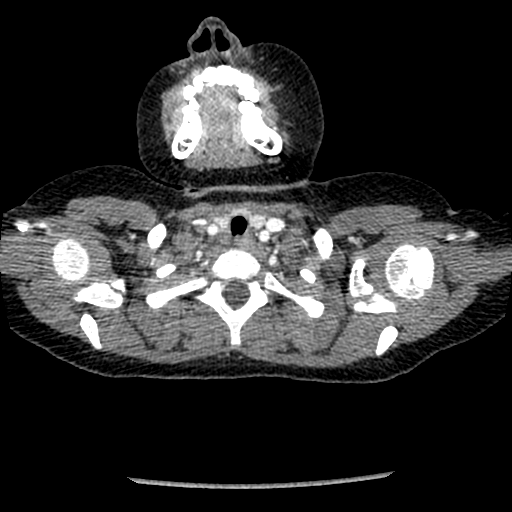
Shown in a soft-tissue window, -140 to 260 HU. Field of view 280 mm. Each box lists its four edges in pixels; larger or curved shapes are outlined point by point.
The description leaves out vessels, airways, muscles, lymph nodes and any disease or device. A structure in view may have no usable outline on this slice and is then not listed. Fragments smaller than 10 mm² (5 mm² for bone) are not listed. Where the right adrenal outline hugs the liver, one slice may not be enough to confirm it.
CT, axial slice, 5 y, boy, IV and oral contrast given.
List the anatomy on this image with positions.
Spinal canal: left=224, top=281, right=248, bottom=307. The esophagus is at left=236, top=235, right=255, bottom=248. The bones are at left=52, top=239, right=88, bottom=280; outline (104, 280) (104, 282) (109, 286) (111, 290) (120, 294) (122, 297) (122, 301) (117, 307) (103, 308) (87, 301) (77, 301) (74, 299) (77, 296) (78, 292) (83, 288) (87, 288) (95, 282) (101, 283); outline (84, 314) (91, 316) (97, 325) (99, 343) (101, 345) (98, 348) (93, 345) (79, 324); left=111, top=280, right=124, bottom=291; outline (200, 278) (205, 279) (205, 285) (197, 289) (181, 293) (169, 299) (158, 308) (153, 308) (147, 302) (146, 299) (148, 295) (151, 293) (154, 293) (161, 289) (167, 289) (179, 285) (182, 282); left=147, top=224, right=166, bottom=248; left=156, top=264, right=175, bottom=278; outline (221, 66) (235, 70) (251, 79) (250, 89) (257, 91) (257, 99) (252, 102) (253, 107) (259, 110) (259, 116) (264, 125) (272, 130) (280, 140) (280, 147) (276, 153) (269, 154) (261, 151) (252, 145) (244, 135) (242, 128) (244, 114) (239, 106) (241, 102) (247, 103) (251, 100) (240, 93) (240, 87) (236, 83) (215, 82) (210, 85) (209, 81) (202, 80) (201, 88) (196, 88) (192, 96) (197, 104) (193, 111) (199, 118) (199, 138) (186, 156) (177, 157) (174, 154) (174, 139) (183, 123) (184, 108) (190, 104) (190, 101) (184, 96) (185, 88) (192, 87) (195, 78) (202, 76) (208, 68) (217, 69); outline (215, 281) (219, 282) (220, 286) (223, 286) (221, 296) (225, 303) (233, 310) (242, 307) (249, 299) (250, 290) (248, 285) (251, 282) (256, 281) (261, 290) (266, 290) (268, 292) (266, 294) (267, 301) (253, 312) (240, 327) (240, 342) (238, 344) (232, 344) (230, 328) (221, 316) (210, 305) (204, 303) (198, 298) (198, 296) (203, 294); left=212, top=249, right=259, bottom=279; outline (267, 272) (269, 272) (291, 294) (299, 296) (310, 296) (320, 302) (323, 305) (321, 314) (318, 317) (310, 317) (308, 315) (308, 312) (292, 297) (267, 288) (264, 285) (264, 280); left=300, top=268, right=315, bottom=283; left=314, top=229, right=332, bottom=258; outline (358, 258) (364, 259) (363, 260) (365, 265) (362, 269) (362, 277) (364, 281) (373, 288) (373, 291) (369, 294) (360, 294) (353, 296) (350, 293) (349, 289) (350, 274) (352, 272) (352, 267); left=354, top=294, right=395, bottom=313; outline (387, 326) (393, 326) (397, 331) (397, 335) (385, 350) (377, 354) (376, 348) (378, 344) (378, 339) (381, 332); left=386, top=245, right=433, bottom=299. Skin surface at outline (211, 22) (245, 42) (284, 46) (307, 65) (317, 86) (323, 112) (323, 136) (316, 159) (316, 171) (320, 176) (331, 178) (373, 171) (401, 174) (427, 184) (456, 206) (510, 221) (510, 298) (493, 325) (401, 375) (374, 383) (324, 383) (276, 377) (108, 377) (66, 363) (25, 340) (14, 330) (1, 299) (1, 217) (37, 189) (64, 174) (92, 166) (133, 162) (137, 156) (137, 108) (146, 84) (158, 70) (183, 55).